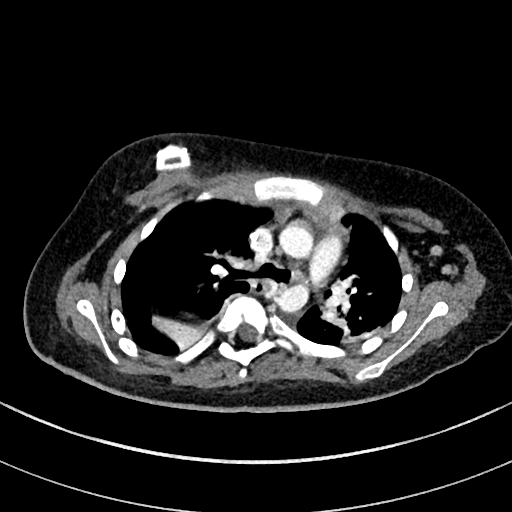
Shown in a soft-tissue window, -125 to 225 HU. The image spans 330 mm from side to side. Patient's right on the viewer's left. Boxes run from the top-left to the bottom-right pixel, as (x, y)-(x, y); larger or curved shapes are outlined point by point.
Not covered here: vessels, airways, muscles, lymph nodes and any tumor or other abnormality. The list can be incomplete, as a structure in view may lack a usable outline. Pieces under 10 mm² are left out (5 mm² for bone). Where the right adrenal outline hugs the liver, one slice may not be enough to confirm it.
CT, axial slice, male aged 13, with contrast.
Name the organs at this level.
Spinal canal, right lung, left lung, thymus and esophagus.
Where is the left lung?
Outline (313, 306) (318, 309) (320, 317) (323, 320) (336, 326) (341, 330) (341, 337) (336, 344) (317, 343) (304, 337) (299, 333) (297, 329) (299, 319) (308, 309); outline (350, 214) (363, 216) (377, 227) (394, 253) (401, 273) (401, 294) (393, 316) (385, 324) (359, 334) (352, 333) (346, 319) (351, 306) (350, 296) (356, 289) (349, 278) (343, 279) (340, 276) (348, 260) (350, 240) (350, 229) (343, 219).
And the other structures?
Spinal canal: outline (242, 324) (250, 324) (255, 328) (256, 337) (252, 341) (244, 341) (239, 337) (238, 328)
Right lung: outline (213, 201) (261, 213) (261, 222) (246, 238) (247, 256) (217, 248) (203, 254) (214, 260) (209, 273) (214, 278) (211, 288) (215, 292) (229, 276) (235, 282) (245, 282) (248, 288) (224, 297) (219, 308) (207, 316) (192, 307) (149, 300) (150, 326) (174, 344) (176, 350) (159, 353) (146, 349) (135, 341) (122, 302) (122, 281) (128, 262) (138, 246) (175, 208) (182, 204)
Thymus: (276, 206)-(291, 221)
Esophagus: (251, 280)-(267, 294)
Bones: outline (82, 299) (87, 300) (91, 304) (99, 330) (109, 350) (116, 359) (116, 362) (111, 360) (106, 353) (100, 335) (92, 321) (78, 310) (77, 303); outline (116, 309) (120, 312) (124, 319) (124, 330) (122, 333) (118, 333) (112, 325) (111, 316) (113, 311); (114, 260)-(125, 282); outline (121, 338) (127, 338) (134, 343) (136, 348) (136, 355) (131, 356) (127, 354) (119, 346) (119, 341); (141, 219)-(156, 238); outline (208, 335) (211, 335) (212, 339) (210, 343) (199, 353) (186, 361) (181, 361) (177, 359) (181, 354) (186, 352); outline (241, 297) (251, 298) (261, 306) (267, 320) (261, 333) (252, 324) (245, 320) (244, 315) (242, 313) (241, 321) (232, 330) (225, 331) (218, 327) (228, 306) (236, 299); outline (265, 340) (272, 342) (273, 345) (253, 357) (245, 365) (236, 359) (226, 357) (220, 352) (219, 349) (220, 345) (224, 342) (229, 345) (235, 352) (238, 352) (241, 350) (248, 350) (254, 348); outline (271, 178) (288, 178) (293, 180) (307, 181) (320, 189) (322, 193) (319, 200) (315, 204) (306, 199) (299, 199) (292, 195) (289, 197) (271, 196) (261, 199) (256, 194) (254, 185) (256, 182); outline (274, 316) (277, 317) (291, 330) (301, 337) (316, 344) (333, 346) (338, 348) (343, 352) (343, 355) (336, 357) (323, 357) (313, 355) (309, 352) (302, 352) (300, 350) (300, 347) (290, 338) (274, 330) (270, 320); (277, 340)-(290, 347); outline (440, 301) (444, 302) (447, 305) (447, 312) (443, 315) (433, 317) (426, 322) (419, 332) (385, 365) (378, 375) (372, 377) (364, 376) (366, 374) (374, 374) (379, 370) (378, 367) (374, 367) (365, 371) (362, 374) (361, 379) (359, 379) (356, 376) (365, 368) (380, 363) (394, 354) (414, 335) (430, 314) (433, 307); (362, 337)-(381, 353); (384, 228)-(397, 249); (392, 311)-(406, 331); (402, 274)-(412, 291)
Skin surface: outline (165, 132) (227, 134) (372, 158) (414, 168) (447, 182) (483, 212) (510, 246) (510, 330) (459, 365) (413, 389) (370, 403) (315, 411) (214, 413) (160, 407) (106, 393) (54, 370) (34, 353) (24, 329) (24, 296) (32, 269) (99, 168) (124, 146)